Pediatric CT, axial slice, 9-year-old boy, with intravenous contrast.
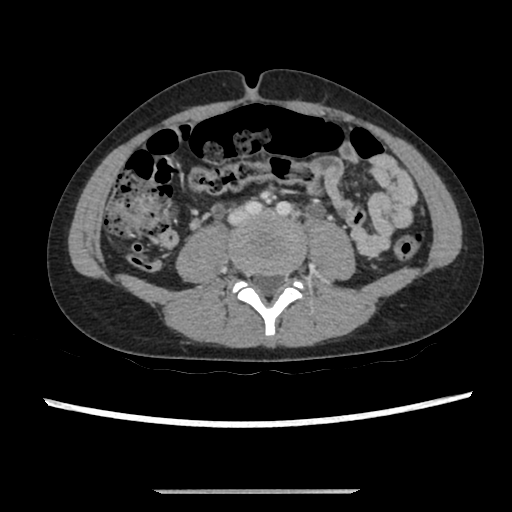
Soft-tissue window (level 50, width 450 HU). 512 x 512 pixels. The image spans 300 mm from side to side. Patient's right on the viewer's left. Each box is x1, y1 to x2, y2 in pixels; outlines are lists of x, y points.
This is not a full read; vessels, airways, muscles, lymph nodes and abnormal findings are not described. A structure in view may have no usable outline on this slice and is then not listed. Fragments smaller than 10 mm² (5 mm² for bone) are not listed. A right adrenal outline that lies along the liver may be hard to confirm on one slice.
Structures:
| Organ or tissue | Where |
|---|---|
| Large intestine | outline [138, 148, 147, 150, 154, 159, 151, 181, 154, 184, 171, 184, 175, 189, 167, 212, 171, 227, 154, 241, 146, 238, 117, 237, 105, 231, 102, 225, 104, 208, 116, 176, 127, 157]; outline [136, 242, 140, 242, 144, 246, 143, 256, 147, 260, 162, 260, 161, 269, 154, 272, 148, 272, 127, 261, 126, 256, 130, 253, 132, 245]; outline [249, 102, 274, 104, 327, 118, 343, 128, 344, 140, 333, 151, 291, 158, 313, 169, 315, 179, 307, 186, 263, 181, 236, 194, 228, 191, 221, 195, 189, 189, 186, 179, 193, 165, 213, 168, 225, 165, 207, 163, 192, 155, 187, 141, 194, 124] with a hole [261, 153, 275, 155, 263, 160, 242, 159]; x1=392 y1=231 x2=425 y2=260 |
| Small intestine | outline [183, 122, 191, 122, 192, 125, 186, 140, 181, 142, 173, 155, 178, 173, 173, 180, 168, 183, 155, 183, 152, 180, 152, 175, 156, 160, 154, 155, 144, 146, 144, 143, 153, 133, 161, 128]; x1=160 y1=229 x2=179 y2=249; outline [355, 126, 366, 128, 380, 140, 398, 165, 410, 174, 418, 193, 418, 200, 411, 207, 413, 223, 408, 228, 397, 228, 389, 247, 377, 257, 361, 255, 357, 251, 350, 236, 352, 228, 337, 213, 327, 194, 315, 197, 306, 189, 317, 180, 311, 160, 325, 155, 338, 156, 338, 149, 349, 139] with a hole [363, 158, 372, 164, 370, 174, 385, 189, 371, 193, 368, 199, 368, 211, 376, 234, 369, 234, 361, 224, 366, 217, 364, 209, 345, 197, 337, 186, 344, 171, 342, 161, 348, 159, 358, 163] |
| Bones | outline [240, 281, 245, 282, 247, 284, 245, 286, 247, 288, 250, 287, 257, 294, 260, 301, 266, 308, 272, 307, 287, 287, 292, 287, 297, 290, 301, 294, 301, 297, 291, 301, 276, 316, 274, 320, 274, 333, 271, 335, 267, 335, 265, 332, 265, 322, 261, 314, 253, 306, 238, 298, 237, 296, 240, 291, 239, 289, 235, 292, 233, 291, 234, 285]; x1=294 y1=281 x2=302 y2=288 |
| Skin surface | outline [275, 69, 315, 74, 359, 94, 410, 129, 452, 170, 475, 210, 483, 242, 481, 278, 466, 308, 435, 334, 409, 345, 377, 353, 306, 361, 154, 359, 117, 351, 83, 333, 64, 314, 54, 297, 46, 258, 54, 212, 78, 167, 127, 115, 177, 82, 219, 70, 254, 79] |